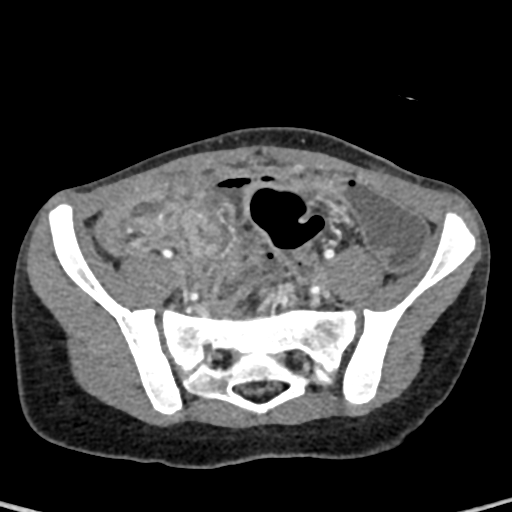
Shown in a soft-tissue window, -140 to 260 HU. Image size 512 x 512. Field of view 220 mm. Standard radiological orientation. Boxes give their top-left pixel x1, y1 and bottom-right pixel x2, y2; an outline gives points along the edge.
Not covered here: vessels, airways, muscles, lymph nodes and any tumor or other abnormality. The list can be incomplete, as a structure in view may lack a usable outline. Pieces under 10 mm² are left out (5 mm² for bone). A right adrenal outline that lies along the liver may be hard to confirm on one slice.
Transverse CT slice, male, 6 years old, with contrast.
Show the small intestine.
Outline [270, 169, 287, 171, 293, 179, 251, 187, 243, 197, 244, 220, 238, 225, 233, 225, 226, 210, 218, 205, 215, 212, 219, 223, 219, 242, 204, 258, 198, 273, 192, 271, 188, 254, 176, 247, 161, 246, 144, 251, 129, 249, 128, 242, 143, 235, 139, 230, 126, 227, 122, 221, 124, 197, 136, 188, 180, 174]; about 16.1 cm² on this slice.
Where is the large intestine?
At x1=94 y1=200 x2=124 y2=255; outline [261, 185, 298, 188, 307, 196, 310, 209, 326, 219, 324, 231, 309, 246, 317, 257, 319, 272, 312, 279, 300, 282, 285, 269, 281, 279, 262, 283, 230, 310, 214, 311, 209, 305, 210, 292, 234, 244, 243, 233, 251, 230, 245, 216, 245, 199, 252, 189]; outline [312, 175, 326, 179, 356, 178, 420, 215, 429, 230, 429, 242, 421, 259, 403, 272, 386, 269, 368, 249, 355, 216, 341, 199, 297, 184, 297, 181]; about 28.3 cm² on this slice.
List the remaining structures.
Skeleton: outline [61, 204, 71, 207, 78, 247, 105, 292, 131, 312, 143, 309, 155, 311, 154, 324, 159, 344, 181, 402, 181, 407, 173, 413, 162, 413, 154, 408, 117, 320, 84, 291, 60, 263, 53, 243, 49, 213]; outline [166, 310, 191, 317, 205, 315, 211, 319, 232, 321, 268, 318, 293, 310, 351, 310, 355, 314, 355, 332, 342, 351, 339, 364, 329, 372, 299, 348, 269, 353, 279, 365, 302, 377, 306, 383, 302, 394, 259, 413, 216, 397, 197, 395, 187, 389, 184, 381, 201, 365, 226, 372, 244, 354, 232, 347, 213, 347, 206, 341, 201, 345, 203, 358, 185, 370, 175, 361, 167, 344, 163, 327] with a hole [258, 368, 265, 368, 264, 374, 270, 379, 287, 381, 289, 388, 263, 404, 245, 400, 231, 390, 236, 383, 259, 379, 261, 377, 256, 374]; x1=316 y1=369 x2=329 y2=381; outline [448, 213, 455, 214, 465, 224, 474, 238, 474, 248, 453, 270, 426, 288, 405, 308, 387, 343, 375, 394, 363, 403, 350, 402, 343, 389, 344, 376, 364, 330, 363, 311, 390, 310, 418, 285, 432, 264]
Outer skin contour: outline [258, 126, 300, 127, 330, 134, 408, 170, 449, 184, 473, 204, 489, 241, 489, 278, 477, 336, 450, 393, 402, 442, 380, 453, 350, 460, 278, 458, 221, 468, 185, 469, 89, 455, 61, 447, 40, 436, 28, 423, 20, 406, 12, 338, 15, 265, 22, 240, 37, 212, 50, 198, 65, 189, 101, 178, 183, 144]